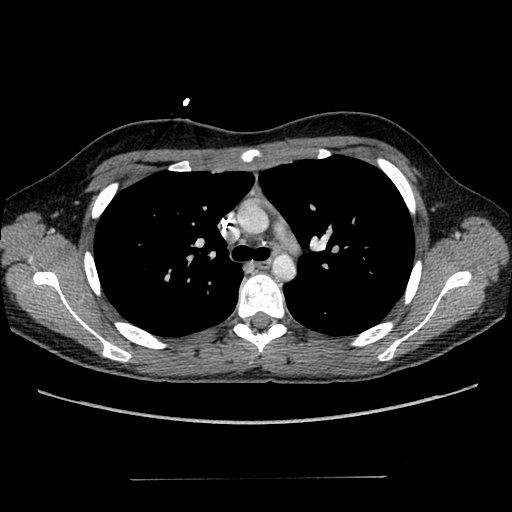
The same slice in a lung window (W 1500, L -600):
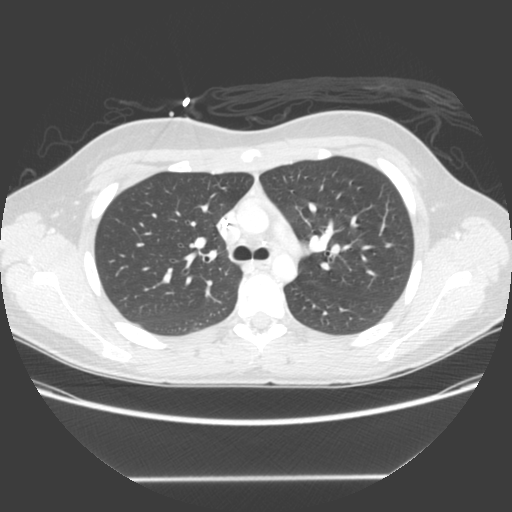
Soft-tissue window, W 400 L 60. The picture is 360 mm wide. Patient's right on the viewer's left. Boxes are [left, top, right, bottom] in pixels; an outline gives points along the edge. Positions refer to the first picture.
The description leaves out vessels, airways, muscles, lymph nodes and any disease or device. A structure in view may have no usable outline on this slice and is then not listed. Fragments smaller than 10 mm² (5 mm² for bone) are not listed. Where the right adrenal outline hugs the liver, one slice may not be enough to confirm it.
Axial CT, boy aged 15, IV and oral contrast given.
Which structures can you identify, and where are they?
| Organ or tissue | Where |
|---|---|
| Right lung | outline 165,171 247,172 253,177 248,191 216,224 225,242 227,256 239,265 242,272 235,305 221,321 183,335 158,335 124,317 105,293 94,257 96,228 108,205 123,190 with a hole 198,237 203,237 206,243 200,249 191,248 189,245 with a hole 212,249 216,256 210,260 206,254 with a hole 189,253 195,256 187,267 185,257 with a hole 170,267 170,280 164,282 163,276 |
| Spinal canal | [250, 311, 269, 329] |
| Esophagus | [256, 261, 270, 269] |
| Left lung | outline 331,156 353,158 383,173 399,193 413,231 413,259 403,291 374,325 345,335 324,333 301,323 290,312 284,294 284,287 298,274 300,259 313,252 324,251 334,233 334,226 330,221 320,235 313,235 307,243 298,239 280,211 280,167 300,160 323,160 with a hole 310,203 316,206 314,212 309,209 with a hole 335,243 340,246 340,251 331,256 329,250 |
| Bones | outline 38,271 49,271 54,273 58,280 59,288 63,297 75,314 99,336 127,352 130,355 130,357 124,361 120,359 112,359 105,356 103,354 104,346 102,342 73,316 62,301 57,290 53,286 48,284 38,285 33,282 33,276; outline 87,253 91,256 97,273 97,278 99,282 98,294 92,289 86,276 84,267 84,257; outline 112,184 116,184 115,193 103,210 98,215 93,216 92,208 96,199 105,188; outline 118,323 126,323 139,328 149,334 158,342 164,344 164,346 160,348 150,348 131,341 124,336 116,327 116,324; [169, 161, 190, 170]; outline 240,323 246,325 254,335 263,335 265,333 266,334 274,324 283,325 285,328 285,332 278,337 270,340 263,347 262,350 259,351 256,345 235,332 234,327; [238, 274, 283, 318]; [242, 150, 259, 161]; [318, 149, 329, 157]; outline 382,323 389,323 391,325 389,331 385,335 369,344 362,346 353,345 353,343 363,332; outline 380,159 389,162 397,168 405,178 411,189 415,202 415,208 413,211 407,205 396,185 381,168 378,163; outline 460,271 468,271 470,273 471,277 467,284 463,286 456,286 449,289 439,299 433,313 427,321 415,332 400,342 396,346 393,355 389,359 380,359 378,357 379,355 383,353 396,340 407,335 425,319 437,300 446,281 450,276; outline 418,262 421,264 420,278 413,297 407,303 405,296 408,282 412,270 |
| Skin surface | outline 339,111 375,114 398,124 455,179 497,204 507,214 511,239 510,296 500,319 487,330 425,365 398,371 375,381 327,385 178,385 131,381 71,365 14,331 1,296 0,231 4,208 16,192 58,168 99,136 132,122 187,118 228,130 253,132 314,114 |